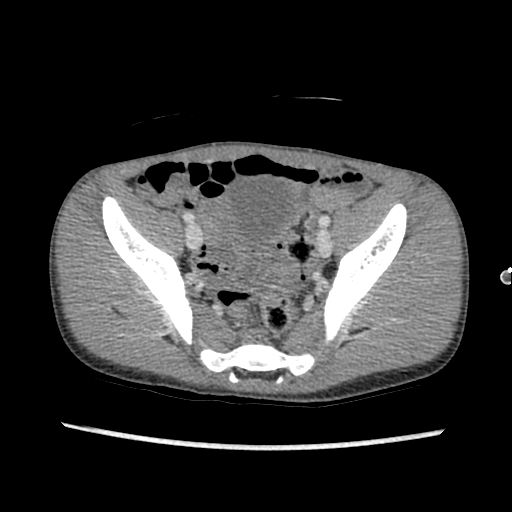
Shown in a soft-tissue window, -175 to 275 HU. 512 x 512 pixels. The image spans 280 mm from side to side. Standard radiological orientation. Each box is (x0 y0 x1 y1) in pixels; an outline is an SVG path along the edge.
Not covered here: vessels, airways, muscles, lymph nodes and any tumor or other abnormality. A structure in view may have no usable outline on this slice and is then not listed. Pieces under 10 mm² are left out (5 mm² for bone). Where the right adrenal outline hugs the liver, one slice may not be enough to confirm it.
CT, axial slice, boy aged 7, with intravenous contrast.
Anatomy:
Small intestine at outline M255 152L297 166H347L367 177L373 188L355 201L324 209L313 202L298 203L295 188L280 175L249 173L233 178L223 195V213L232 236L243 250L249 255H257L284 237L258 298L240 316L233 317L217 302L207 282L192 266V256L205 240L198 216L192 211L168 209L144 199L136 192L133 180L139 170L159 160H211Z; 40.1 cm². Urinary bladder: outline M254 175L280 178L294 189L296 196L289 222L279 236L258 253H251L237 239L225 210V196L230 184L238 178Z; 12.6 cm². Rectum: (244 322 263 339). Large intestine at outline M311 205L317 209L314 230L317 259L293 304L290 326L283 333L275 334L263 321L259 307L260 297L294 218L303 208Z; 12.3 cm². Bones at outline M108 196L117 202L127 220L144 239L171 256L176 263L184 282V295L192 311L191 343L181 336L162 304L148 291V287L111 244L103 223L102 211L103 202Z; outline M249 344L271 346L278 352L288 356L309 354L314 361L305 372L295 375L287 366L270 370H250L236 365H229L221 371H214L209 369L200 358L201 352L205 349L219 353H227Z; (230 375 235 381); (276 378 281 383); outline M397 203L405 208L406 225L394 258L366 295L356 305L347 309L335 335L328 339L324 306L340 260L366 240Z. Skin surface at outline M214 142L323 150L412 170L436 182L459 214L469 262L465 324L457 349L448 362L435 373L417 381L348 399L318 403L203 395L143 385L104 375L81 362L60 333L49 282L50 239L67 193L83 175L99 166L123 160L159 158Z.